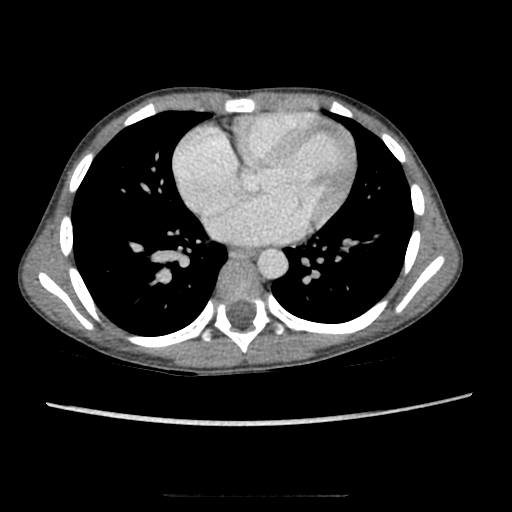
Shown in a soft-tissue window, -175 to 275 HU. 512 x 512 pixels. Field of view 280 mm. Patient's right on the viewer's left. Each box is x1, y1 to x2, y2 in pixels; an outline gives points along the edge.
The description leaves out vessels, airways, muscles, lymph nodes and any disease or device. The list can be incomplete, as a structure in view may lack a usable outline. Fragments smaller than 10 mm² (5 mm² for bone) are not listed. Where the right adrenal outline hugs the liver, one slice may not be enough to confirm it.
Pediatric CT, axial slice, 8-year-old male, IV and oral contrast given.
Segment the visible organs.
The right lung is at outline [162, 112, 204, 112, 208, 115, 192, 125, 175, 144, 171, 152, 171, 175, 181, 201, 205, 234, 197, 237, 195, 242, 207, 248, 214, 243, 220, 244, 227, 257, 217, 272, 209, 297, 193, 320, 162, 335, 140, 335, 116, 324, 94, 300, 74, 256, 72, 208, 94, 159, 112, 139, 125, 128] with a hole [141, 181, 150, 187, 151, 194, 140, 188] with a hole [177, 227, 181, 229, 179, 236, 165, 234] with a hole [129, 239, 142, 243, 146, 251, 134, 254, 127, 244] with a hole [178, 245, 192, 249, 190, 264, 186, 268, 170, 264, 172, 280, 166, 285, 157, 284, 149, 288, 147, 282, 159, 266, 145, 256, 156, 249, 174, 249]. Heart at outline [280, 111, 323, 114, 351, 134, 357, 167, 349, 192, 324, 224, 297, 243, 270, 247, 222, 243, 207, 232, 180, 195, 172, 168, 174, 150, 186, 132, 211, 118]. Spinal canal at outline [238, 300, 245, 300, 252, 304, 255, 308, 253, 318, 247, 325, 244, 326, 234, 325, 229, 320, 226, 313, 228, 307]. Esophagus: x1=229 y1=246 x2=255 y2=259. Left lung: outline [335, 116, 343, 116, 359, 124, 376, 136, 393, 155, 409, 188, 413, 216, 403, 261, 391, 286, 362, 313, 346, 321, 327, 323, 291, 313, 274, 296, 272, 284, 290, 270, 285, 249, 308, 245, 314, 248, 320, 231, 352, 190, 358, 171, 356, 141, 351, 131] with a hole [374, 233, 381, 234, 376, 242, 355, 246, 348, 254, 343, 252, 340, 262, 333, 260, 343, 237, 363, 241] with a hole [302, 255, 312, 263, 319, 255, 325, 260, 318, 265, 320, 277, 306, 286, 300, 280, 309, 271, 299, 261]. Bones: outline [40, 273, 44, 273, 67, 294, 76, 310, 92, 325, 90, 329, 85, 327, 80, 322, 61, 298, 46, 289, 41, 284, 39, 278]; outline [66, 217, 69, 219, 72, 232, 72, 244, 67, 254, 65, 254, 62, 251, 59, 241, 61, 222]; outline [87, 155, 91, 156, 89, 166, 78, 186, 72, 190, 70, 189, 69, 183, 71, 177, 77, 165]; outline [72, 269, 74, 269, 79, 274, 89, 293, 97, 319, 90, 314, 75, 292, 70, 278, 70, 270]; x1=125 y1=104 x2=154 y2=124; outline [210, 301, 213, 306, 213, 312, 207, 323, 197, 335, 174, 344, 156, 348, 142, 346, 132, 341, 132, 338, 135, 337, 164, 336, 181, 330, 192, 323, 200, 315]; outline [257, 300, 261, 301, 264, 304, 264, 310, 268, 320, 261, 330, 249, 342, 244, 352, 228, 335, 215, 324, 217, 320, 217, 309, 220, 306, 224, 307, 225, 315, 230, 324, 229, 330, 231, 332, 247, 333, 253, 331, 256, 328, 253, 323, 253, 320, 256, 316]; outline [242, 98, 249, 99, 254, 103, 254, 108, 251, 111, 228, 111, 226, 109, 227, 101, 239, 100]; outline [269, 296, 272, 296, 283, 309, 293, 316, 303, 320, 322, 324, 342, 324, 361, 316, 379, 303, 383, 302, 385, 305, 377, 317, 361, 329, 344, 334, 326, 334, 307, 330, 297, 330, 293, 327, 289, 327, 271, 312, 268, 305]; x1=331 y1=102 x2=351 y2=116; x1=382 y1=134 x2=405 y2=161; outline [439, 256, 443, 258, 442, 264, 436, 272, 419, 288, 405, 306, 398, 312, 396, 310, 397, 306, 411, 289, 421, 273]; outline [416, 231, 420, 235, 419, 246, 414, 262, 407, 272, 405, 270, 406, 250, 413, 233]; x1=411 y1=185 x2=424 y2=214. The skin surface is at outline [186, 86, 320, 88, 349, 96, 385, 117, 404, 136, 427, 171, 459, 242, 461, 270, 450, 291, 417, 321, 379, 341, 330, 359, 257, 373, 190, 375, 155, 371, 99, 353, 44, 320, 24, 298, 18, 270, 24, 251, 74, 150, 101, 119, 123, 104, 149, 92].